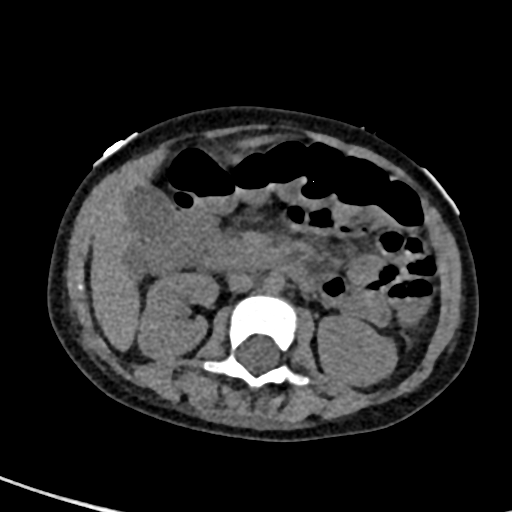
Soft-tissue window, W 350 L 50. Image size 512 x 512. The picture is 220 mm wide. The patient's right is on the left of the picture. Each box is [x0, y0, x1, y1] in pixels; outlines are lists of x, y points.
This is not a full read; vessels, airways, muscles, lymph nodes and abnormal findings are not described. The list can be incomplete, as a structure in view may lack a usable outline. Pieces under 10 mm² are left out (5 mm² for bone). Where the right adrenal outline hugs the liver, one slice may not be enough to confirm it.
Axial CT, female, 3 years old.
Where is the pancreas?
Outline 245,232 255,232 270,237 276,246 285,246 288,249 287,255 282,257 260,251 248,246 242,238.
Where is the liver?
Outline 156,154 163,154 165,159 154,174 131,187 121,197 124,219 131,231 129,258 139,313 131,343 126,349 120,350 105,334 94,308 94,235 100,216 118,186 136,167; [235, 135, 272, 148].
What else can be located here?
- Gallbladder: outline 137,188 154,189 161,192 167,198 171,206 173,220 170,227 165,232 160,234 146,233 135,229 128,222 124,211 123,199 127,193
- Large intestine: outline 293,138 317,140 367,158 405,181 421,198 424,223 416,228 376,229 367,223 347,223 330,205 316,208 272,195 266,205 245,205 230,214 220,236 197,267 147,277 140,282 136,280 131,254 133,233 162,236 174,225 175,208 167,171 171,159 180,149 198,145 221,163 230,165 253,150; outline 415,279 428,280 433,285 434,296 423,332 413,343 407,343 400,334 400,323 390,302 388,293 391,287
- Right kidney: outline 188,271 208,274 219,285 219,293 211,305 189,305 193,312 206,320 205,334 195,348 182,355 166,358 148,356 138,343 138,330 149,293 164,278
- Duodenum: outline 225,236 234,236 251,250 285,260 298,266 311,278 313,291 302,291 290,275 277,269 268,268 221,273 204,270 201,265 206,255
- Spinal canal: outline 256,336 264,336 270,339 279,351 279,361 277,365 268,371 258,375 252,373 238,360 239,348 246,341
- Small intestine: outline 289,205 312,210 331,208 347,226 366,225 376,231 400,230 419,234 435,253 438,273 433,278 398,281 386,290 387,301 393,310 393,319 386,328 374,327 355,315 337,312 320,298 313,276 289,258 290,249 285,244 276,244 272,237 276,216
- Left kidney: outline 328,315 355,318 380,336 391,337 397,351 395,370 381,381 363,387 350,385 328,375 318,355 318,324
- Skeleton: outline 231,356 254,378 258,378 274,369 285,367 293,375 301,379 306,378 307,382 295,383 287,377 285,377 280,382 268,381 259,386 256,386 251,385 241,377 229,375 223,371 213,371 207,369 204,366 207,362 224,362; outline 258,296 280,300 292,309 295,316 295,325 291,341 285,349 282,349 270,335 258,332 249,334 234,348 232,347 230,331 235,309 244,300
- Outer skin contour: outline 238,105 294,110 362,128 427,171 454,203 467,236 477,277 475,338 465,364 453,381 408,417 364,433 295,442 258,441 205,433 156,419 111,398 81,372 60,343 47,305 50,259 65,209 89,170 111,146 140,130 181,114